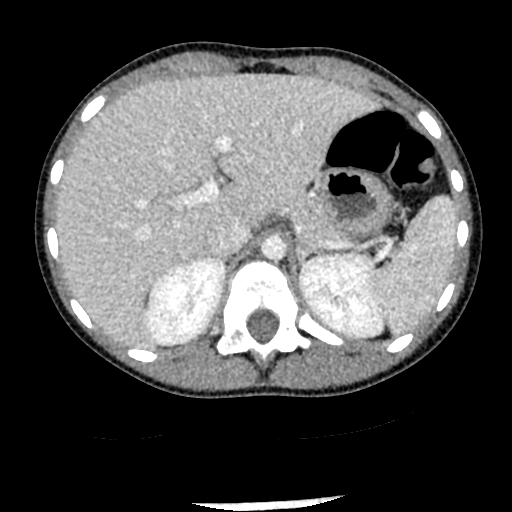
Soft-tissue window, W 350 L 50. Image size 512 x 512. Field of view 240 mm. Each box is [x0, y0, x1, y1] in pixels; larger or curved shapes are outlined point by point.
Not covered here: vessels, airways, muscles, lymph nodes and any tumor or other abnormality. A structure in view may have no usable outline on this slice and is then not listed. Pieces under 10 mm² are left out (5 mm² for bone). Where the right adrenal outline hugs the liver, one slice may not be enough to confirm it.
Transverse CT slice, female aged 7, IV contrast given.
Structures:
- Vertebral canal: [245, 308, 280, 340]
- Liver: outline 242,73 323,78 356,90 381,105 345,119 332,132 309,187 284,216 265,218 246,243 231,255 193,255 176,260 161,271 148,288 143,316 145,330 155,350 124,347 97,328 72,293 66,278 56,221 57,195 66,160 90,119 129,88 169,77
- Spleen: outline 442,193 452,199 457,209 456,246 451,271 443,291 426,316 409,331 395,336 388,328 374,279 390,260 414,216 429,198
- Stomach: outline 328,168 359,170 378,177 393,199 394,214 390,222 380,231 368,235 353,235 341,229 328,215 320,198 321,179
- Pancreas: outline 312,193 317,195 321,207 330,222 339,230 356,240 356,245 348,249 324,250 313,247 300,237 294,225 293,211
- Large bowel: outline 377,109 390,109 402,114 416,131 432,141 437,155 437,172 422,187 399,190 375,171 324,163 324,154 335,132 346,122
- Left adrenal: [294, 241, 317, 268]
- Right kidney: outline 200,257 220,258 224,264 223,288 211,322 201,334 189,341 170,346 158,345 150,336 146,323 152,287 175,264
- Left kidney: outline 334,252 364,252 372,256 375,264 372,285 384,320 384,329 380,335 368,338 344,337 320,322 306,304 299,288 301,268 311,257
- Bone: [47, 228, 58, 257]; [50, 160, 63, 183]; [71, 299, 91, 327]; [81, 96, 104, 121]; [128, 349, 156, 362]; outline 252,262 272,265 285,277 297,306 294,325 297,332 309,341 307,347 299,344 291,351 274,348 264,357 253,348 225,354 218,350 218,342 225,334 224,308 230,294 231,281 244,266 with a hole 258,306 271,309 280,318 276,334 264,345 255,341 245,326 247,316; outline 306,313 317,324 337,336 342,342 338,345 327,343 301,328 299,326 299,320; [388, 334, 412, 352]; [418, 111, 440, 138]; [437, 284, 454, 310]; [451, 170, 462, 191]; [457, 221, 468, 245]
- Body surface (skin): outline 199,41 259,47 320,46 358,54 384,67 417,91 450,128 469,164 479,198 482,224 479,268 470,297 453,327 430,352 408,368 369,387 339,395 189,397 158,389 116,367 86,345 59,313 40,270 34,233 38,183 55,137 79,102 120,67 164,46